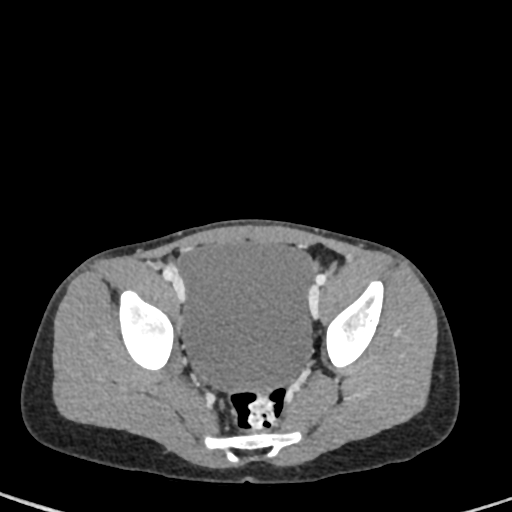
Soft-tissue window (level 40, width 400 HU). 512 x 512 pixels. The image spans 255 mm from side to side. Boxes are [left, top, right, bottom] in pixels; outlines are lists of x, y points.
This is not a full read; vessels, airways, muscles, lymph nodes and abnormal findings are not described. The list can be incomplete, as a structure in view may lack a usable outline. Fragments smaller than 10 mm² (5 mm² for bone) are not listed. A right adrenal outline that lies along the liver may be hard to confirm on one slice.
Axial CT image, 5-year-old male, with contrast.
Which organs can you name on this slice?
Urinary bladder, rectum and large intestine.
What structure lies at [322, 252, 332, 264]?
Large intestine.
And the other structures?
Urinary bladder: outline 243,242 291,246 310,258 313,268 307,291 310,354 297,376 288,381 223,389 205,383 190,361 183,336 186,289 175,264 182,253 195,248
Rectum: [226, 385, 289, 433]
Skeleton: outline 125,291 134,292 144,302 157,308 166,316 172,326 173,339 169,356 166,362 156,370 145,368 137,363 130,355 124,342 119,310 121,295; outline 294,432 298,432 300,438 296,442 282,446 277,453 272,456 268,455 274,447 272,445 249,448 235,447 230,445 227,447 209,448 205,442 207,437 225,439 260,434 284,435 291,434; [227, 452, 237, 461]; outline 373,281 379,281 383,287 381,309 375,331 364,350 352,362 338,367 332,363 327,351 327,329 332,321 351,305
Outer skin contour: outline 243,218 283,220 360,237 392,248 420,270 443,307 457,356 459,407 455,422 445,438 401,463 310,484 287,486 209,485 116,471 65,457 39,443 22,416 21,387 40,321 63,280 84,261 105,250 202,224